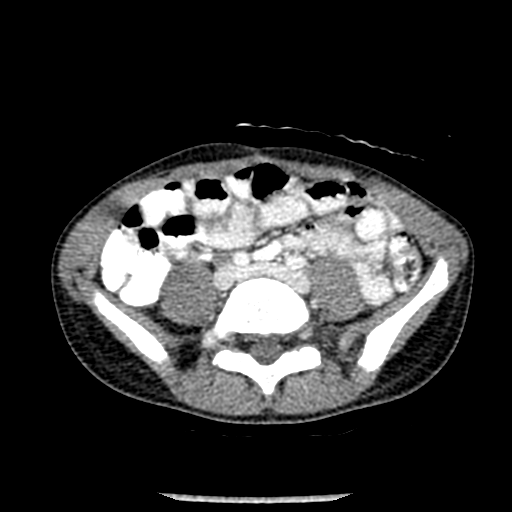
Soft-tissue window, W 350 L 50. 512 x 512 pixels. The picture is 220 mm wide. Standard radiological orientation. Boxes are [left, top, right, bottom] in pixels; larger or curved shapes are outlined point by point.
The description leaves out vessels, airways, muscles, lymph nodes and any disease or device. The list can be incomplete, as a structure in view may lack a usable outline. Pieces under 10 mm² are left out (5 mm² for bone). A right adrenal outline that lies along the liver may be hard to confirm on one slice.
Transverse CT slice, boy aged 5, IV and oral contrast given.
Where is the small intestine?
Outline 262,161 276,162 309,178 354,178 395,212 403,227 392,232 386,251 386,272 394,293 391,300 375,308 369,307 355,268 349,261 313,252 285,253 260,261 252,259 244,251 231,249 208,261 172,260 159,228 144,215 141,197 170,180 226,174; about 38.6 cm² on this slice.
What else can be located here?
Large intestine: outline 134,202 139,204 145,220 157,229 170,264 156,300 144,307 128,305 111,293 104,285 100,271 104,245 123,213; [388, 230, 422, 293]; about 12.5 cm² on this slice
Skeleton: outline 97,293 101,294 111,304 151,334 161,345 166,353 166,356 157,361 141,352 124,331 100,312 95,302; outline 307,346 313,347 319,353 320,363 312,368 284,375 275,383 273,390 268,394 248,375 240,371 225,369 213,363 215,356 226,349 233,353 248,354 260,365 270,365 282,355 294,350 298,351; outline 259,279 276,281 289,287 305,304 308,312 306,321 297,329 286,333 262,334 232,330 222,334 215,332 218,318 232,291 239,284; outline 440,259 447,266 447,285 421,305 404,323 389,347 385,358 375,369 369,370 359,364 358,361 363,353 369,334 419,293
Outer skin contour: outline 216,142 260,147 301,146 350,158 402,182 461,224 473,249 471,298 459,340 448,360 430,380 393,401 326,419 290,425 247,426 213,421 134,399 105,385 84,367 62,331 52,294 52,257 64,228 90,200 129,173 180,150